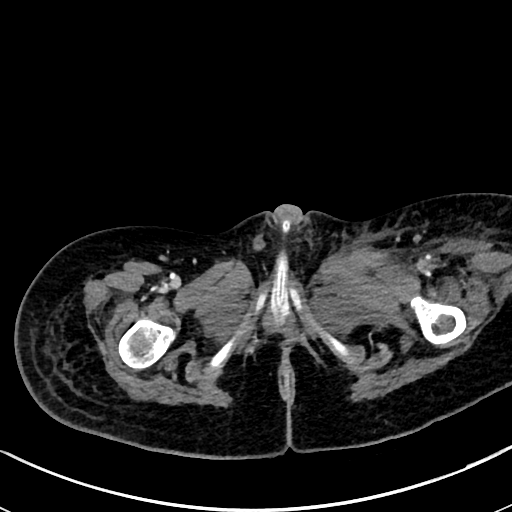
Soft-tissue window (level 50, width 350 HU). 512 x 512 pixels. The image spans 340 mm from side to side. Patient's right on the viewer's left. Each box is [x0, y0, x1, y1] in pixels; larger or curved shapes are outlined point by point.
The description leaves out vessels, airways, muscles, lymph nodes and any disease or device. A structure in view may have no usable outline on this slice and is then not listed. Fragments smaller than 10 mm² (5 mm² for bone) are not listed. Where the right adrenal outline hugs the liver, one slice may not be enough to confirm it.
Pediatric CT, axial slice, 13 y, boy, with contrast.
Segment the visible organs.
| Label | Position |
|---|---|
| Upper right femur | [119, 320, 174, 368] |
| Upper left femur | [411, 297, 465, 343] |
| Remaining bones | [212, 344, 230, 365]; [334, 341, 343, 351] |
| Body surface (skin) | outline 464,192 511,196 511,386 416,433 368,447 286,453 272,459 191,459 144,451 71,429 40,407 22,379 14,349 14,328 20,303 42,267 59,250 82,236 121,226 164,226 214,233 280,206 295,206 347,220 364,220 428,198 |